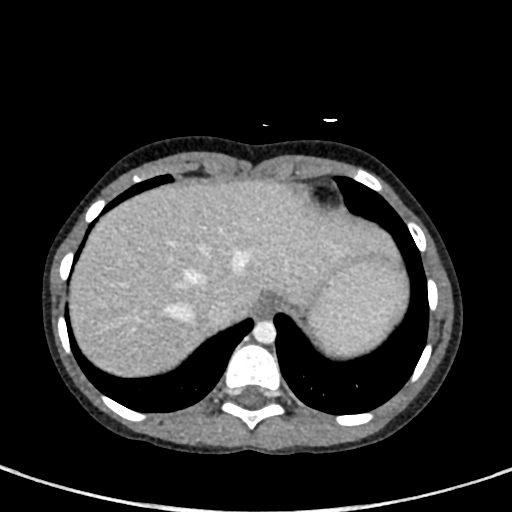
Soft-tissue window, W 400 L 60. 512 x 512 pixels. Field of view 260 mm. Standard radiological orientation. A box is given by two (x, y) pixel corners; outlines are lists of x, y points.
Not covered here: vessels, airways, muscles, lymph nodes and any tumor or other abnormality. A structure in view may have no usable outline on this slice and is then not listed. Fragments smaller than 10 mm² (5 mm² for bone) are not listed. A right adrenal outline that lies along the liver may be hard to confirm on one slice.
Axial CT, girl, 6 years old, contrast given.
Outlined structures:
Liver at outline (213, 177) (253, 177) (299, 184) (321, 208) (348, 212) (383, 228) (391, 236) (401, 260) (377, 253) (349, 257) (335, 265) (316, 284) (302, 309) (265, 290) (249, 313) (212, 333) (166, 371) (123, 376) (96, 365) (84, 355) (78, 344) (69, 308) (72, 276) (92, 228) (103, 215) (144, 192) (174, 182). Right lung: outline (246, 320) (251, 321) (251, 328) (232, 350) (212, 388) (194, 403) (172, 411) (139, 411) (106, 395) (84, 373) (72, 346) (73, 341) (92, 366) (110, 376) (122, 379) (157, 377) (176, 370) (208, 340); outline (159, 176) (169, 176) (170, 180) (144, 189) (113, 204) (113, 202) (120, 195) (133, 186). Spinal canal at (235, 386)-(267, 410). Esophagus: (254, 294)-(273, 318). Left lung at outline (340, 178) (348, 178) (372, 190) (399, 217) (419, 253) (427, 298) (425, 342) (411, 372) (383, 402) (356, 413) (324, 411) (305, 403) (294, 392) (280, 367) (276, 349) (278, 328) (274, 321) (280, 314) (286, 316) (321, 360) (349, 365) (363, 361) (383, 348) (402, 327) (410, 312) (412, 278) (408, 260) (394, 236) (380, 222) (353, 211) (347, 205) (337, 181). Stomach: outline (368, 254) (391, 258) (402, 264) (408, 280) (407, 306) (393, 330) (368, 352) (348, 359) (330, 357) (315, 342) (304, 318) (304, 309) (315, 288) (333, 269) (346, 260). Bones: (58, 318)-(69, 351); (59, 253)-(72, 279); (86, 200)-(104, 221); outline (103, 397) (109, 398) (129, 410) (143, 415) (144, 417) (138, 421) (126, 419) (108, 407) (104, 402) (102, 398); outline (226, 403) (231, 403) (249, 411) (260, 410) (269, 405) (276, 404) (280, 406) (283, 411) (280, 414) (262, 418) (251, 428) (240, 417) (225, 411) (222, 407); (226, 345)-(279, 390); (337, 414)-(371, 426); (355, 170)-(381, 190); (408, 223)-(425, 250); (412, 346)-(431, 380); (428, 280)-(437, 309). Skin surface at outline (181, 136) (213, 136) (247, 143) (291, 140) (339, 142) (378, 159) (420, 204) (435, 226) (453, 264) (461, 294) (462, 329) (457, 352) (445, 379) (430, 401) (404, 426) (381, 441) (343, 454) (271, 455) (246, 451) (195, 457) (171, 453) (114, 433) (98, 422) (72, 394) (54, 363) (44, 329) (42, 283) (49, 250) (73, 210) (117, 161) (147, 144).